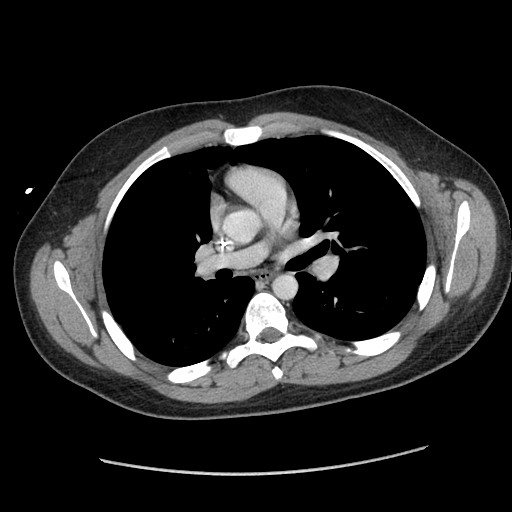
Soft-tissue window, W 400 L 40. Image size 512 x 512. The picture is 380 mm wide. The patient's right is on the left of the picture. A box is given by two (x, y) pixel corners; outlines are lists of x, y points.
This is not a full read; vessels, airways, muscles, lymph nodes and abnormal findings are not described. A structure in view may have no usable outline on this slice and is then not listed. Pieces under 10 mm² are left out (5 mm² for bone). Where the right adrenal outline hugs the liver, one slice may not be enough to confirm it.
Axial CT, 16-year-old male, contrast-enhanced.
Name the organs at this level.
Right lung, left lung, esophagus and spinal canal.
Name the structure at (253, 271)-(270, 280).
Esophagus.
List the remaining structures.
Right lung: outline (219, 146) (230, 149) (220, 165) (205, 169) (211, 185) (211, 237) (203, 243) (200, 236) (196, 232) (194, 234) (199, 246) (193, 254) (193, 276) (207, 282) (214, 280) (219, 270) (226, 269) (233, 278) (250, 278) (253, 292) (235, 332) (220, 349) (195, 363) (166, 365) (145, 355) (128, 336) (124, 324) (114, 317) (102, 275) (106, 239) (122, 199) (151, 166) (168, 158)
Left lung: outline (303, 136) (342, 140) (369, 155) (401, 187) (421, 221) (425, 237) (425, 268) (421, 280) (415, 285) (413, 302) (393, 326) (373, 337) (334, 337) (310, 327) (294, 312) (293, 303) (300, 286) (296, 278) (299, 272) (306, 272) (317, 282) (327, 282) (338, 270) (344, 252) (369, 249) (361, 244) (346, 247) (339, 239) (337, 229) (325, 230) (329, 221) (340, 212) (328, 215) (317, 229) (304, 236) (300, 230) (302, 214) (288, 180) (264, 165) (241, 159) (233, 163) (230, 161) (239, 146) with a hole (334, 296) (338, 299) (335, 309) (332, 304); outline (324, 241) (327, 241) (329, 243) (329, 246) (322, 255) (313, 259) (301, 269) (293, 270) (287, 267) (287, 264) (293, 258) (305, 254) (311, 248) (317, 246); (332, 243)-(341, 253)
Spinal canal: (262, 328)-(277, 340)
Bones: outline (57, 261) (65, 268) (68, 273) (71, 290) (75, 296) (75, 299) (88, 317) (96, 334) (94, 336) (90, 331) (89, 326) (74, 299) (57, 284) (54, 275) (54, 264); outline (104, 313) (111, 317) (131, 344) (133, 359) (126, 356) (112, 339) (104, 323); outline (164, 147) (166, 148) (169, 155) (152, 163) (135, 178) (121, 197) (114, 211) (108, 219) (110, 208) (118, 192) (129, 177) (143, 162); (169, 362)-(208, 382); (225, 126)-(261, 144); outline (260, 293) (269, 294) (277, 300) (283, 308) (287, 326) (284, 332) (271, 325) (264, 327) (254, 338) (257, 342) (270, 344) (291, 334) (310, 338) (315, 343) (315, 347) (293, 345) (284, 350) (275, 360) (261, 354) (251, 353) (244, 356) (233, 367) (228, 363) (227, 357) (232, 350) (238, 346) (243, 346) (250, 340) (251, 338) (246, 328) (246, 312) (251, 300); (272, 367)-(282, 378); outline (328, 132) (336, 132) (339, 134) (355, 138) (367, 144) (394, 163) (411, 184) (417, 194) (419, 203) (416, 204) (411, 199) (405, 189) (389, 170) (375, 157) (355, 143); outline (394, 332) (398, 334) (398, 338) (387, 349) (380, 353) (374, 355) (360, 355) (356, 352) (358, 349) (356, 344) (357, 342) (370, 340); outline (430, 267) (432, 267) (435, 271) (434, 283) (427, 303) (422, 308) (420, 308) (418, 291) (424, 278) (424, 275) (427, 269); outline (465, 201) (467, 202) (470, 214) (469, 227) (460, 238) (455, 250) (452, 276) (449, 289) (447, 291) (446, 281) (452, 260) (452, 255) (455, 248) (458, 210) (461, 204)
Skin surface: outline (296, 86) (339, 86) (380, 98) (460, 148) (490, 175) (510, 217) (511, 272) (510, 287) (480, 338) (453, 362) (392, 389) (295, 411) (222, 419) (166, 419) (137, 413) (100, 397) (54, 370) (38, 353) (24, 327) (14, 287) (14, 256) (26, 225) (70, 161) (101, 132) (142, 112) (189, 102) (244, 98)